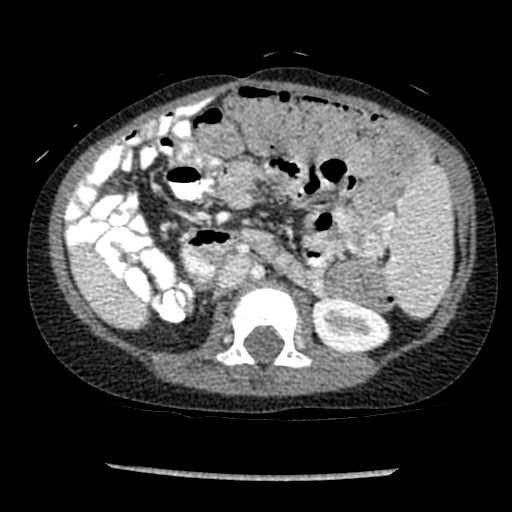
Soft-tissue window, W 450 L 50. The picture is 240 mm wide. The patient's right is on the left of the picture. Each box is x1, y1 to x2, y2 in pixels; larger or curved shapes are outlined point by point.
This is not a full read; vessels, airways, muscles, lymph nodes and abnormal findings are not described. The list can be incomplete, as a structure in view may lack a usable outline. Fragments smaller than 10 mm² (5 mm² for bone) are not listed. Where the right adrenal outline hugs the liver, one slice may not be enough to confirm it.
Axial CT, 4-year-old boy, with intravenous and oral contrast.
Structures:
- Small bowel: outline [217, 94, 189, 119, 189, 130, 202, 153, 225, 162, 247, 154, 255, 158, 278, 155, 314, 167, 328, 159, 345, 163, 347, 172, 357, 181, 347, 193, 332, 200, 330, 208, 337, 238, 356, 256, 341, 257, 328, 264, 322, 278, 325, 294, 316, 297, 255, 247, 236, 241, 228, 246, 215, 266, 211, 285, 206, 289, 196, 287, 180, 256, 179, 240, 184, 231, 198, 227, 256, 230, 282, 244, 307, 271, 302, 237, 309, 213, 284, 201, 266, 201, 240, 211, 212, 197, 201, 203, 177, 199, 165, 178, 168, 158, 159, 153, 144, 171, 115, 173, 101, 186, 98, 195, 128, 188, 138, 191, 141, 213, 153, 238, 181, 279, 195, 292, 192, 315, 173, 323, 149, 308, 90, 242, 79, 241, 68, 254, 64, 217, 77, 182, 110, 145, 162, 112]
- Liver: outline [80, 244, 90, 246, 115, 278, 144, 306, 146, 318, 140, 326, 128, 328, 112, 325, 103, 320, 88, 304, 76, 284, 71, 266, 72, 253]
- Large bowel: outline [237, 87, 294, 91, 341, 100, 393, 120, 429, 145, 435, 160, 431, 165, 418, 169, 404, 188, 388, 243, 380, 255, 361, 256, 338, 233, 332, 204, 348, 195, 359, 182, 358, 176, 348, 170, 349, 164, 344, 159, 331, 156, 310, 164, 271, 152, 261, 156, 243, 152, 229, 159, 208, 153, 199, 145, 191, 130, 193, 120]; outline [354, 260, 383, 260, 385, 262, 385, 286, 393, 302, 393, 306, 390, 309, 380, 311, 360, 301, 346, 297, 335, 297, 329, 293, 326, 283, 326, 273, 328, 270, 337, 264]
- Vertebral canal: x1=246 y1=328 x2=280 y2=362
- Left kidney: outline [325, 299, 344, 300, 372, 310, 386, 321, 389, 327, 388, 337, 378, 345, 358, 352, 341, 351, 328, 345, 319, 337, 314, 322, 314, 309, 320, 301]
- Spleen: outline [428, 168, 442, 168, 446, 175, 453, 216, 453, 261, 449, 283, 436, 309, 427, 317, 415, 317, 407, 314, 394, 299, 388, 283, 388, 263, 404, 194, 415, 176]
- Bone: outline [262, 289, 279, 290, 290, 297, 298, 321, 293, 332, 293, 346, 297, 352, 311, 361, 308, 365, 293, 367, 274, 363, 285, 342, 270, 324, 255, 326, 243, 339, 243, 346, 253, 359, 253, 363, 229, 365, 217, 358, 218, 354, 226, 352, 234, 343, 235, 331, 232, 319, 241, 298]
- Body surface (skin): outline [287, 65, 344, 75, 374, 86, 441, 123, 469, 153, 489, 198, 497, 251, 495, 310, 477, 355, 454, 382, 437, 394, 410, 405, 387, 409, 302, 410, 267, 414, 191, 411, 123, 399, 89, 385, 51, 351, 38, 329, 30, 305, 26, 273, 28, 230, 34, 206, 47, 179, 91, 129, 159, 88, 193, 76, 223, 74, 244, 77, 270, 67]